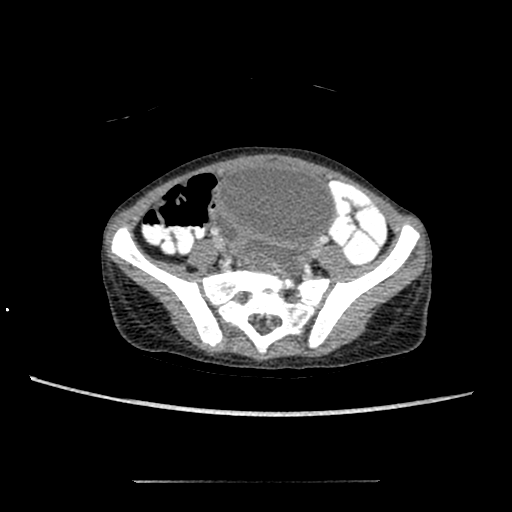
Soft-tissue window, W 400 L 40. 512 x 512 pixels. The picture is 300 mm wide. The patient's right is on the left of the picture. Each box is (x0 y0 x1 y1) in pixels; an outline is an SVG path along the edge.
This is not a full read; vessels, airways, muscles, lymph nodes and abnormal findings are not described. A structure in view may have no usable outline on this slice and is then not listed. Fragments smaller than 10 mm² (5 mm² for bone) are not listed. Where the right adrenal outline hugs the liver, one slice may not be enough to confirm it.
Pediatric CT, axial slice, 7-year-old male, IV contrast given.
Anatomy:
Small intestine at outline M325 176L345 182L363 192L376 205L385 219L387 228L385 241L374 258L366 264L355 265L350 262L329 233L334 217V202Z; 12.2 cm². Large intestine: outline M200 172H212L217 175L216 199L219 210L235 231V236L228 240L212 220L206 234L197 239L184 255L167 254L159 246L146 242L141 232V219L146 211L168 189Z; 16.3 cm². The urinary bladder is at outline M266 163H282L306 170L321 179L329 191L331 218L323 232L305 247L282 245L248 233L224 216L218 196L223 178L237 168Z; 25.8 cm². Rectum: (235 235 304 275); 6.0 cm². Bones: outline M121 228L127 230L137 250L151 264L180 279L196 283L201 297L221 332V339L217 343L211 345L202 340L194 321L182 301L165 283L112 251L113 238Z; outline M244 270L275 276L281 281L303 283L309 279H327L329 282L299 332L288 333L274 340L262 352L242 329L223 318L219 312L223 304H215L210 300L202 281L226 271Z with a hole M281 287L299 289L303 303H285L276 293Z with a hole M240 290L252 293L251 299L243 306L228 300Z with a hole M254 312L278 315L282 319V325L261 336L247 322V317Z; outline M405 225L412 227L419 237L403 263L393 273L360 294L344 310L322 342L314 347L310 346L309 339L313 326L335 285L338 282H350L376 268L395 247Z. The skin surface is at outline M245 146L296 148L331 158L359 174L422 223L431 245L432 275L427 326L417 346L400 355L344 367L265 371L228 368L145 351L122 336L112 318L102 279V237L109 219L129 197L168 172L202 156Z.